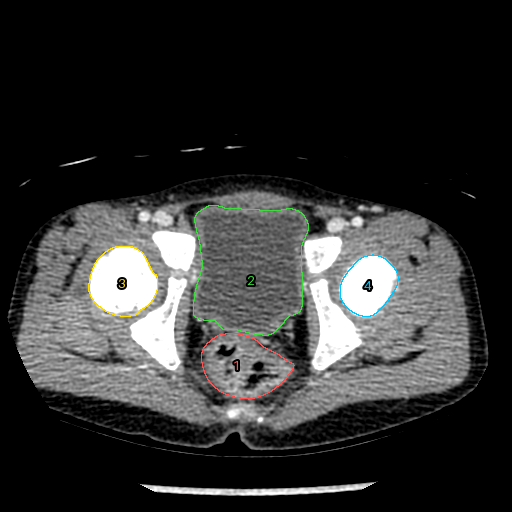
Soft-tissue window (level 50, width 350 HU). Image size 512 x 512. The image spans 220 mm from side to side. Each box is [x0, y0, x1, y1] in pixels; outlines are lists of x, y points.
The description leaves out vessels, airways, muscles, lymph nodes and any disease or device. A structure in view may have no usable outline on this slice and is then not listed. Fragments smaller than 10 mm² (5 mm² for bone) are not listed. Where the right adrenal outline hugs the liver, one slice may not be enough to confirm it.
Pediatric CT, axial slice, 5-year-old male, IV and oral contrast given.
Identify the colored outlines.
1: rectum
2: urinary bladder
3: right femoral head
4: left femoral head
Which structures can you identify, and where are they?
The urinary bladder is at outline 208,205 260,210 292,208 307,220 308,230 301,246 302,306 271,334 222,329 214,320 203,320 193,315 194,292 202,267 194,217. Rectum: outline 225,333 238,333 254,338 264,347 293,363 292,370 278,386 258,397 240,398 219,391 204,373 201,352 212,338. The right femoral head is at outline 115,246 132,246 141,251 157,276 157,290 153,299 135,315 120,316 105,311 93,301 88,291 94,263 105,251. Left femoral head at outline 372,254 385,258 396,270 398,280 394,291 385,304 373,315 362,316 352,312 344,305 340,298 340,284 347,271 358,259. The other bones are at outline 170,277 177,280 183,278 186,281 174,317 173,337 179,360 175,369 167,368 153,357 131,336 130,329 133,323 145,317 149,312 157,309 165,302 168,294 168,279; [152, 231, 195, 270]; [304, 237, 341, 273]; outline 321,279 327,282 329,299 339,307 354,325 361,343 323,369 317,369 314,367 312,361 318,346 320,326 310,285. Skin surface: outline 238,173 296,178 336,192 404,208 446,230 459,243 470,262 487,339 483,370 469,392 437,412 384,431 329,445 283,451 262,451 235,442 204,448 171,445 99,427 54,408 28,372 10,322 14,281 33,235 55,215 80,204 152,192 197,178.